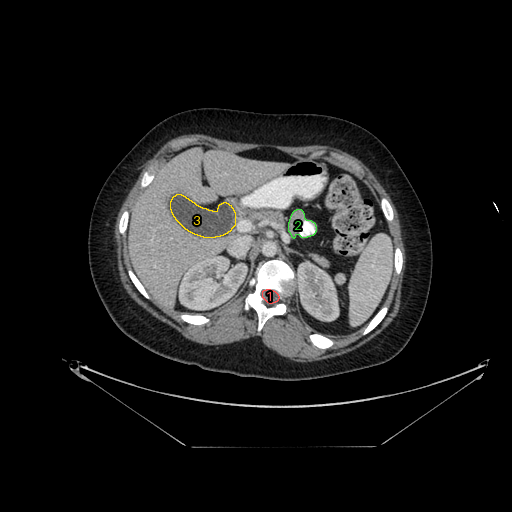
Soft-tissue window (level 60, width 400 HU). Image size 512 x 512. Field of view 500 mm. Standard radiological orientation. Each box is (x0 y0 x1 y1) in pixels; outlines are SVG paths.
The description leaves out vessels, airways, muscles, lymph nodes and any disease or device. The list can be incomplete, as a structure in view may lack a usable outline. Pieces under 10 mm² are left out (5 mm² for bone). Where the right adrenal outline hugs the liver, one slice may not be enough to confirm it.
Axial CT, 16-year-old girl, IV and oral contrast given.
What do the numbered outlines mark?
1: spinal canal
2: small intestine
3: gallbladder
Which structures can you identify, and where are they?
Spinal canal at (262 289 279 303). Liver at outline M195 147L204 152L219 149L251 160L290 165L244 193L219 194L212 202L198 203L181 192L170 196L169 212L186 232L199 238L233 234L236 237L218 253L186 268L179 279L174 305L168 309L152 297L132 265L128 250L130 217L137 199L159 171L174 157Z. Gallbladder: (170 194 235 237). Spleen: outline M379 233L386 234L391 240V277L371 314L360 324L352 326L349 320V279L366 246Z. Stomach at outline M305 159L321 162L327 170L328 181L318 196L310 201L294 199L284 209H247L239 203L241 197L251 193L297 162Z. The pancreas is at outline M254 211L281 212L283 215L285 229L281 230L275 223L269 219L252 220L249 217V215Z; outline M311 252L318 254L328 260L329 267H324L311 258L308 255Z. Small intestine: (288 209 316 238). Large intestine: outline M339 174L350 175L361 196L373 200L374 223L369 230V237L365 245L354 256H343L334 252L333 241L336 234L331 222L335 211L327 208L324 202L330 182Z. Left adrenal gland at outline M283 244L290 249L302 254L303 256L294 252L286 253Z. Right kidney: outline M217 255H222L229 260L227 268L229 270L240 262L247 266L243 282L230 298L215 307L205 310L185 307L179 300V287L185 273L194 264Z. The left kidney is at (297 261 339 321). The bones are at (119 212 128 232); outline M129 272H131L143 286L148 296L147 297L136 287L130 277Z; (142 173 153 185); (182 315 207 325); outline M271 260H281L290 268L294 275L287 280L283 279L279 282L280 291L263 288L260 291V296L262 298L261 302L267 308L275 307L278 304H283L286 307V310L282 314L273 315L268 318L259 330L257 312L249 304L247 305L248 306L246 309V299L248 295L251 293L252 294L256 289L258 282L257 273L259 268Z; (251 280 255 283); (310 334 332 348); outline M383 308H386V312L382 319L367 333H364L365 329L370 322Z; (381 199 393 220); (394 249 402 272). Skin surface at outline M196 108L333 116L364 128L392 154L421 203L429 226L432 254L425 308L412 336L394 357L379 365L330 377L275 381L219 373L174 361L143 347L118 328L98 295L88 261V230L96 198L117 164L149 130L174 114Z.